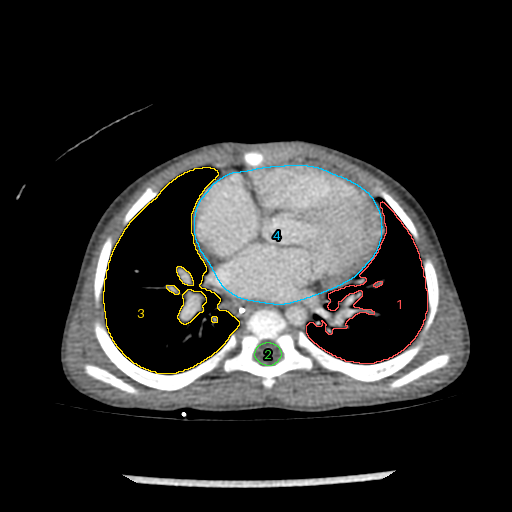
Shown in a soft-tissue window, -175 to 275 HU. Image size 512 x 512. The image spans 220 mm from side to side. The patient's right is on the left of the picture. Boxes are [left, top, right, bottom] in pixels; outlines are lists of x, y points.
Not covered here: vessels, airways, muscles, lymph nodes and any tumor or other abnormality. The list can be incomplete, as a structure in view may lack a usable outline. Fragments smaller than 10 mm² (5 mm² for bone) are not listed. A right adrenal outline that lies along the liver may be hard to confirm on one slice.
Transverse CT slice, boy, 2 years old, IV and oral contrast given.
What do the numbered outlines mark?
1: left lung
2: spinal canal
3: right lung
4: heart
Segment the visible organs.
- Spinal canal: [254, 342, 281, 365]
- Right lung: outline 202,167 214,168 218,175 199,196 191,214 193,242 206,266 199,285 214,292 220,298 217,307 228,311 239,325 216,352 200,363 176,373 156,373 133,363 116,346 108,332 103,303 106,270 112,251 129,222 169,182 184,172 with a hole 178,266 190,274 192,285 183,283 179,278 with a hole 188,289 200,291 206,301 202,305 203,310 184,324 177,316 183,305 182,295; about 30.2 cm² on this slice
- Left lung: outline 382,201 407,229 417,248 425,277 427,311 415,338 397,354 374,363 345,361 314,343 306,333 306,325 313,322 320,326 322,320 330,334 333,328 345,328 346,321 359,312 374,313 370,309 353,306 362,295 360,290 339,301 335,310 328,309 327,305 330,301 328,293 366,280 359,274 378,251 386,232 380,207; about 17.5 cm² on this slice
- Heart: outline 284,165 318,167 346,178 368,192 381,217 379,245 373,257 354,277 321,293 284,304 243,299 221,285 200,251 194,234 196,207 211,185 229,173; about 38.1 cm² on this slice
- Esophagus: [234, 302, 258, 317]
- Skeleton: outline 86,366 94,366 106,371 133,388 135,391 129,392 123,390 108,382 94,377 87,372; [94, 240, 111, 298]; outline 96,325 99,325 105,331 117,350 128,361 142,370 157,375 171,376 182,374 196,368 214,357 228,343 232,336 235,338 235,344 223,353 210,370 201,374 187,385 173,390 163,390 143,384 122,371 109,358 101,346 96,335; outline 149,188 155,193 155,195 126,221 125,217 129,210; outline 263,310 274,312 284,321 285,325 277,333 277,336 290,336 294,349 311,361 311,367 309,368 290,369 274,376 272,378 274,381 269,387 263,383 265,378 260,375 241,369 227,371 224,367 227,360 231,360 241,353 244,337 255,335 248,328 248,322 257,312 with a hole 266,337 275,337 284,353 284,358 274,366 261,366 251,359 251,354 258,341; [245, 153, 262, 165]; outline 300,332 315,347 327,355 342,362 354,365 367,366 379,364 391,360 416,347 418,347 418,349 406,364 393,373 377,380 363,381 341,371 333,370 324,366 306,347 299,343; outline 382,193 388,195 401,208 413,224 416,235 414,235 407,227; outline 442,355 446,355 448,357 447,361 442,366 420,375 415,379 402,385 396,387 393,387 391,385 395,381 422,366 430,360; [425, 262, 438, 327]
- Outer skin contour: outline 280,140 311,142 358,158 390,176 413,197 435,233 465,316 469,351 461,372 448,385 424,397 333,411 291,411 278,407 203,410 188,406 170,411 146,411 107,405 79,391 64,370 62,336 86,249 110,205 133,182 151,170 199,148 224,142 268,143